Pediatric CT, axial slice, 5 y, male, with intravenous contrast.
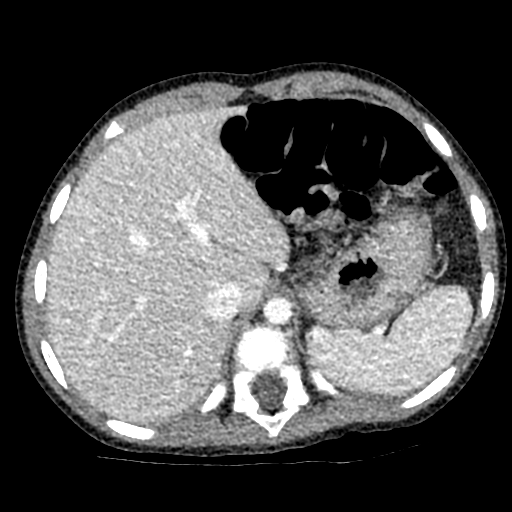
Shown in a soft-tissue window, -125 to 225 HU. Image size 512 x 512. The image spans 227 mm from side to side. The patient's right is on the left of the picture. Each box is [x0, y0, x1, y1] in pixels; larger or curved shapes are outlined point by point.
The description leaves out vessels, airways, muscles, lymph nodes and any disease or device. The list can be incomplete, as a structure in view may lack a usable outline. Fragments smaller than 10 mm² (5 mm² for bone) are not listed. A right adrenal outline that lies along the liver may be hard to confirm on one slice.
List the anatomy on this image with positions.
Vertebral canal: [250, 371, 286, 410]
Liver: outline 222,107 246,108 224,116 217,127 216,138 257,200 279,226 287,243 286,250 269,273 257,303 232,320 215,375 199,401 181,415 158,423 139,424 118,419 97,410 80,397 68,382 51,343 46,315 46,276 54,236 78,181 95,157 112,141 154,118
Spleen: outline 443,284 458,284 468,290 473,318 459,353 421,387 385,398 363,395 330,382 310,362 308,345 320,332 332,328 355,328 385,335 415,298 427,289
Stomach: outline 409,208 424,210 431,227 430,276 423,289 397,313 369,328 329,326 312,317 301,302 301,288 322,275 343,250 362,240 381,220
Large bowel: outline 332,93 375,99 410,119 453,169 459,179 458,189 450,195 431,196 392,185 379,185 371,192 371,219 346,234 301,231 275,215 260,200 221,144 218,138 220,124 230,114 244,113 253,101
Bone: [34, 262, 45, 300]; [42, 342, 65, 384]; [50, 186, 69, 221]; [106, 123, 121, 137]; [109, 420, 152, 439]; [203, 386, 224, 410]; outline 257,328 267,328 282,335 286,346 282,363 298,372 301,386 307,397 306,401 274,435 246,413 234,407 236,397 234,380 246,369 240,360 238,347 243,336 with a hole 265,367 278,367 288,384 284,397 285,409 273,416 263,415 257,411 257,403 248,387 253,375; [314, 373, 333, 391]; outline 450,368 454,371 453,375 441,389 416,405 407,407 404,404 407,400 418,394 437,377; [426, 125, 449, 154]; [470, 196, 485, 228]; [481, 274, 493, 315]
Body surface (skin): outline 308,62 362,68 399,86 448,130 485,181 510,245 510,251 507,251 507,277 510,277 510,282 483,357 467,382 444,406 426,419 398,429 347,435 268,455 222,458 132,453 98,441 75,424 41,387 25,359 17,331 15,292 18,267 30,226 48,187 96,121 120,100 141,88 189,73 249,73